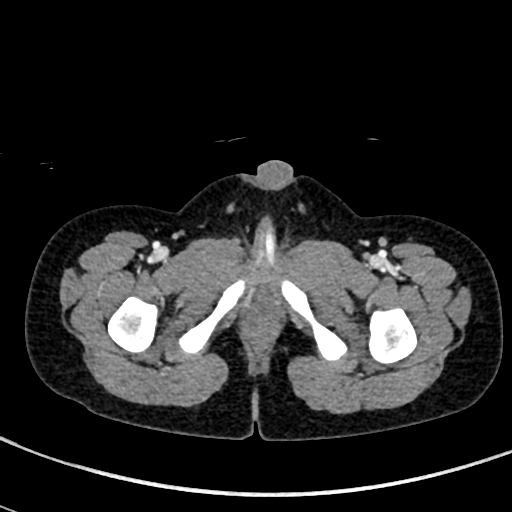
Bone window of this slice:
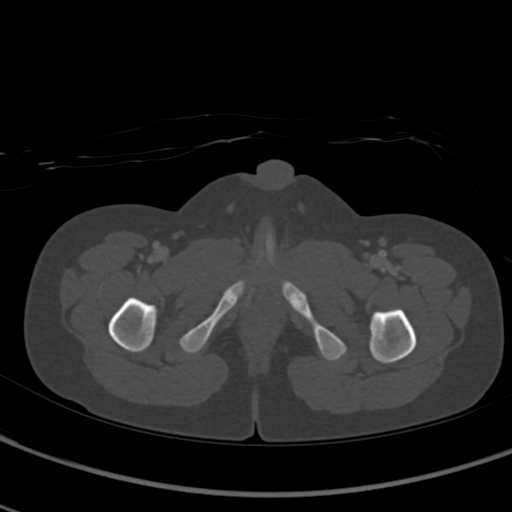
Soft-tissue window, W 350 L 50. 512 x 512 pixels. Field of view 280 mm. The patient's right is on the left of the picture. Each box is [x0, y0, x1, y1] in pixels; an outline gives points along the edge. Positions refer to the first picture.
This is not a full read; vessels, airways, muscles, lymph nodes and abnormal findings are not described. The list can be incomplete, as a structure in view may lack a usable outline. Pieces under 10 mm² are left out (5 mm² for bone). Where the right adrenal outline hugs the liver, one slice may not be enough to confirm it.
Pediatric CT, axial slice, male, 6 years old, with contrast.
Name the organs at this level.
Upper right femur and upper left femur.
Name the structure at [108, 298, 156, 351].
Upper right femur.
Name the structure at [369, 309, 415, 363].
Upper left femur.
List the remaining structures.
Remaining bones: outline 240,280 243,282 242,292 237,298 234,305 216,322 201,348 195,352 185,351 179,343 180,339 188,331 209,317 216,308 223,293 230,286; outline 285,281 292,283 304,293 307,304 315,321 333,333 344,344 346,350 337,359 327,359 323,356 318,347 312,324 294,309 284,296 282,292 282,284
Body surface (skin): outline 273,161 287,164 318,181 362,214 409,214 430,218 460,231 481,249 491,265 499,289 503,346 495,377 473,404 426,423 355,437 315,441 224,440 164,433 112,421 61,397 42,382 26,348 26,299 38,258 62,225 84,212 105,206 131,204 166,210 177,208 220,178 248,172